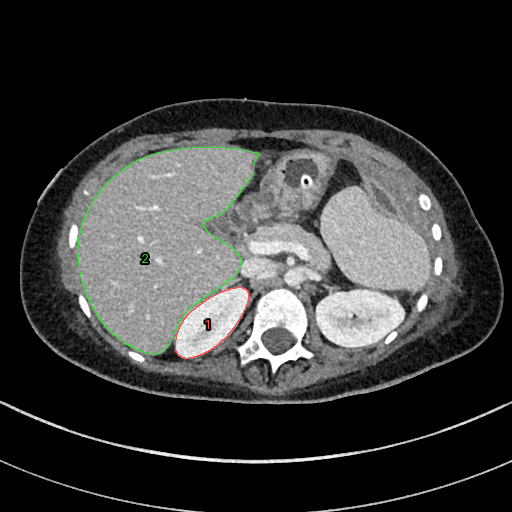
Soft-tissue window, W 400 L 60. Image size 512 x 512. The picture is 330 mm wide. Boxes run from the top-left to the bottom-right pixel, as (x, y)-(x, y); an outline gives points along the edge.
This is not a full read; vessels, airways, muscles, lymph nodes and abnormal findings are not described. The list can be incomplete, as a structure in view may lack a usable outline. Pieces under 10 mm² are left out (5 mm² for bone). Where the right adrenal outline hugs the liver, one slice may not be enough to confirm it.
CT, axial slice, boy, 13 years old, with contrast.
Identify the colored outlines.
1: right kidney
2: liver
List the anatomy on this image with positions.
Spinal canal: outline (273, 328) (280, 328) (286, 330) (292, 337) (292, 343) (290, 347) (283, 352) (275, 353) (269, 351) (264, 347) (261, 342) (262, 334) (266, 330)
Liver: outline (189, 147) (238, 148) (259, 154) (251, 177) (235, 199) (222, 213) (202, 224) (208, 232) (236, 251) (240, 265) (232, 278) (183, 315) (167, 347) (151, 354) (123, 342) (96, 314) (80, 277) (78, 237) (89, 206) (119, 171) (145, 156)
Gallbladder: (214, 216)-(229, 230)
Spleen: outline (348, 187) (362, 189) (376, 212) (410, 226) (421, 236) (428, 249) (430, 266) (420, 289) (370, 287) (358, 283) (341, 270) (322, 235) (320, 222) (328, 201)
Stomach: outline (299, 150) (317, 151) (337, 160) (335, 170) (320, 198) (313, 206) (300, 209) (290, 220) (261, 220) (254, 226) (249, 225) (240, 213) (242, 198) (260, 188) (262, 178) (276, 161)
Pancreas: outline (271, 223) (296, 224) (316, 236) (330, 256) (331, 264) (329, 270) (326, 273) (321, 273) (312, 268) (310, 265) (310, 254) (308, 250) (297, 240) (249, 241) (245, 238) (258, 227)
Duodenum: outline (234, 203) (237, 204) (239, 215) (246, 225) (246, 227) (241, 231) (234, 228) (228, 218) (228, 211) (232, 204)
Right adrenal gland: (222, 278)-(240, 289)
Left adrenal gland: (322, 284)-(339, 288)
Right kidney: outline (235, 287) (242, 287) (248, 291) (248, 301) (239, 320) (227, 336) (216, 346) (200, 355) (189, 358) (178, 355) (175, 350) (175, 339) (178, 328) (186, 315) (209, 297)
Left kidney: outline (353, 289) (372, 290) (393, 298) (404, 311) (403, 319) (381, 338) (365, 345) (347, 347) (331, 341) (318, 326) (315, 316) (316, 306) (332, 293)
Bones: (69, 225)-(77, 247); (79, 296)-(90, 316); (129, 352)-(143, 361); outline (280, 289) (293, 294) (303, 307) (306, 326) (299, 342) (312, 355) (310, 357) (301, 355) (294, 360) (289, 359) (281, 363) (274, 371) (267, 358) (258, 357) (242, 363) (248, 357) (241, 355) (238, 349) (252, 334) (260, 300) (270, 292) with a hole (280, 320) (286, 323) (285, 326) (298, 341) (283, 354) (273, 356) (263, 346) (260, 336) (267, 328) (274, 326); (385, 331)-(396, 343); (417, 295)-(426, 310); (419, 195)-(430, 209); (432, 224)-(440, 239); (434, 258)-(441, 274)
Skin surface: outline (206, 98) (246, 98) (350, 108) (392, 124) (428, 148) (463, 190) (499, 264) (503, 302) (499, 319) (489, 335) (466, 354) (406, 381) (377, 391) (320, 403) (233, 403) (153, 395) (107, 381) (53, 351) (28, 321) (20, 294) (22, 245) (40, 195) (63, 166) (106, 132) (155, 108)